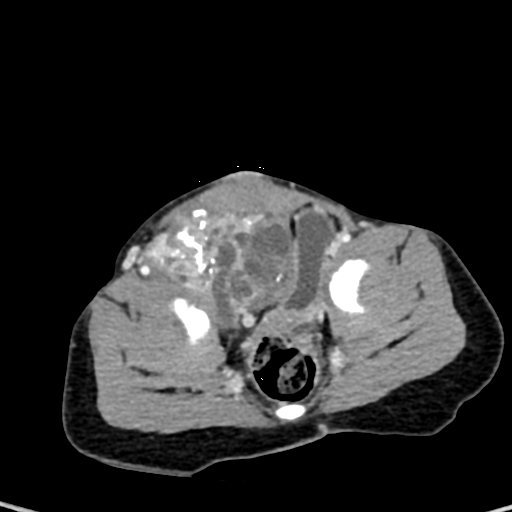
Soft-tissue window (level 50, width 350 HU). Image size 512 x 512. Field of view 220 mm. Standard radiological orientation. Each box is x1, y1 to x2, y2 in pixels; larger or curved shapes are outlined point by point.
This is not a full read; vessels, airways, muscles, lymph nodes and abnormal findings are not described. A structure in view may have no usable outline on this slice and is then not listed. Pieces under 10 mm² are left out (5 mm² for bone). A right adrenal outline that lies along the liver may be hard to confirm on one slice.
Pediatric CT, axial slice, 2 y, female, with contrast.
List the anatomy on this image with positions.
- Large intestine: x1=295 y1=333 x2=317 y2=353
- Urinary bladder: outline [307, 208, 318, 208, 327, 212, 335, 222, 335, 233, 325, 255, 319, 302, 312, 313, 304, 315, 281, 311, 277, 305, 289, 292, 294, 280, 296, 249, 294, 216, 296, 212]; 6.7 cm²
- Rectum: outline [271, 327, 282, 329, 305, 346, 317, 361, 319, 367, 317, 383, 312, 394, 303, 401, 293, 403, 270, 401, 252, 382, 248, 370, 250, 345, 259, 333]; 7.7 cm²
- Uterus and cervix: x1=264 y1=311 x2=299 y2=327
- Bones: outline [177, 299, 184, 300, 189, 307, 193, 306, 204, 312, 207, 316, 209, 327, 203, 336, 196, 339, 194, 343, 190, 340, 190, 336, 183, 321, 174, 309, 174, 302]; x1=276 y1=405 x2=303 y2=418; x1=329 y1=260 x2=367 y2=312
- Skin surface: outline [240, 171, 260, 172, 290, 180, 364, 214, 424, 228, 442, 238, 459, 256, 499, 319, 504, 347, 491, 379, 444, 427, 420, 436, 331, 435, 278, 453, 222, 463, 191, 475, 161, 475, 123, 469, 90, 459, 73, 446, 62, 420, 62, 394, 70, 337, 79, 315, 108, 278, 126, 241, 147, 218, 178, 196]